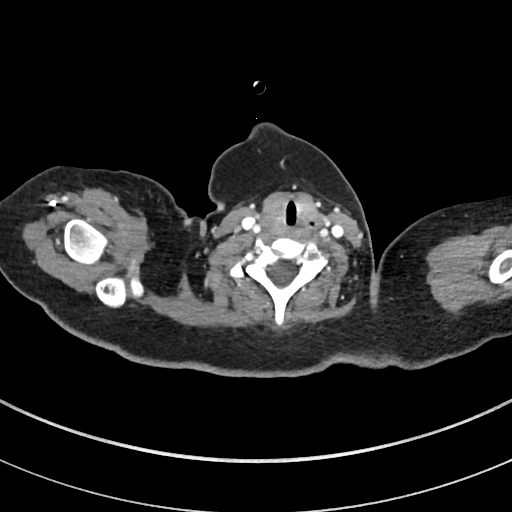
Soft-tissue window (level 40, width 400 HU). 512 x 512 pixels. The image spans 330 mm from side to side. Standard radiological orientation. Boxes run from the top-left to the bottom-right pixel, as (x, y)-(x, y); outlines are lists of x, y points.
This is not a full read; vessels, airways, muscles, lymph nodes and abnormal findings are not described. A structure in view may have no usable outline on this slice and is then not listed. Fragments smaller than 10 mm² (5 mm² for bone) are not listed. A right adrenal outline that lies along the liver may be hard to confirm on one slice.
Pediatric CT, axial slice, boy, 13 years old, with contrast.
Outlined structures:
[{"structure": "vertebral canal", "location": ["(273, 261)-(296, 283)"]},
{"structure": "bone", "location": ["(64, 219)-(106, 263)", "(96, 278)-(125, 305)", "(131, 280)-(141, 294)", "(230, 263)-(243, 277)", "outline (280, 238) (287, 238) (303, 244) (304, 246) (298, 255) (301, 258) (304, 256) (308, 245) (312, 243) (316, 251) (310, 250) (307, 253) (306, 259) (313, 260) (322, 256) (326, 260) (326, 263) (310, 280) (300, 286) (288, 298) (284, 308) (283, 319) (278, 323) (276, 321) (274, 301) (270, 293) (246, 271) (246, 267) (253, 264) (262, 252) (256, 244) (256, 241) (259, 239) (278, 257) (264, 266) (265, 275) (278, 289) (287, 287) (299, 273) (302, 262) (298, 261) (297, 256) (283, 257) (281, 251) (272, 247) (272, 244)", "(489, 250)-(511, 283)"]},
{"structure": "body surface (skin)", "location": ["outline (262, 125) (272, 125) (297, 136) (331, 159) (355, 192) (372, 242) (378, 249) (436, 210) (510, 195) (510, 336) (494, 339) (465, 354) (420, 369) (337, 364) (296, 377) (230, 377) (144, 365) (88, 343) (59, 326) (1, 276) (1, 198) (33, 176) (57, 166) (132, 172) (159, 183) (182, 208) (199, 215) (210, 206) (208, 185) (216, 160)"]}]